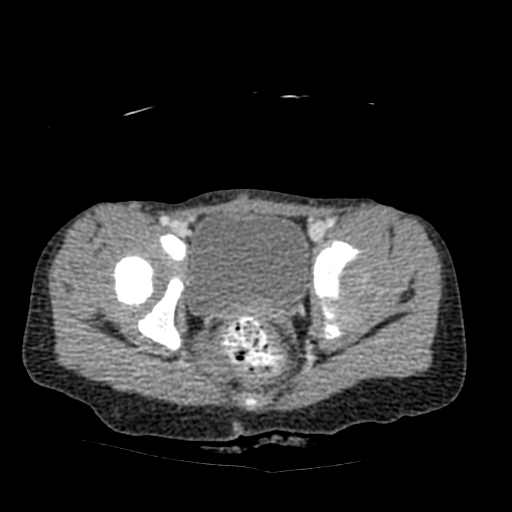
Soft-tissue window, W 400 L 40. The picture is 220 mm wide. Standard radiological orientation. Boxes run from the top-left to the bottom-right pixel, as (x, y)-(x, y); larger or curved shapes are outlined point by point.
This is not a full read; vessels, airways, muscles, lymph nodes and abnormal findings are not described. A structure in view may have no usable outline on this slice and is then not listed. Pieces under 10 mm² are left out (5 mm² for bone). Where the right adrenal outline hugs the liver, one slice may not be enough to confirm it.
CT, axial slice, 4 y, girl, with intravenous and oral contrast.
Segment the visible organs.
Right femoral head at (115, 257)-(151, 304); about 2.7 cm² on this slice. The urinary bladder is at outline (218, 214) (269, 216) (289, 220) (300, 227) (309, 255) (304, 291) (299, 300) (288, 305) (253, 304) (203, 314) (188, 308) (192, 234) (200, 220); about 19.4 cm² on this slice. Rectum: outline (241, 314) (266, 318) (277, 334) (281, 367) (271, 381) (262, 385) (246, 385) (234, 378) (215, 348) (216, 335) (221, 323); about 7.0 cm² on this slice. Other bones: outline (173, 278) (177, 278) (183, 285) (173, 311) (173, 326) (180, 340) (178, 347) (175, 349) (172, 349) (144, 335) (138, 328) (138, 322) (150, 313) (154, 306) (163, 298) (168, 288) (168, 284); (160, 234)-(185, 260); outline (335, 241) (346, 243) (358, 251) (354, 257) (344, 264) (338, 274) (337, 297) (320, 297) (316, 293) (314, 287) (314, 265) (320, 253) (324, 249) (330, 247); (325, 324)-(339, 337). Outer skin contour at outline (225, 189) (263, 189) (320, 198) (367, 199) (414, 214) (431, 225) (450, 254) (461, 299) (466, 369) (457, 394) (445, 405) (426, 413) (356, 425) (303, 445) (260, 444) (217, 450) (184, 441) (120, 433) (80, 402) (38, 382) (24, 359) (23, 335) (34, 270) (53, 235) (77, 214) (98, 204) (132, 200) (176, 201).